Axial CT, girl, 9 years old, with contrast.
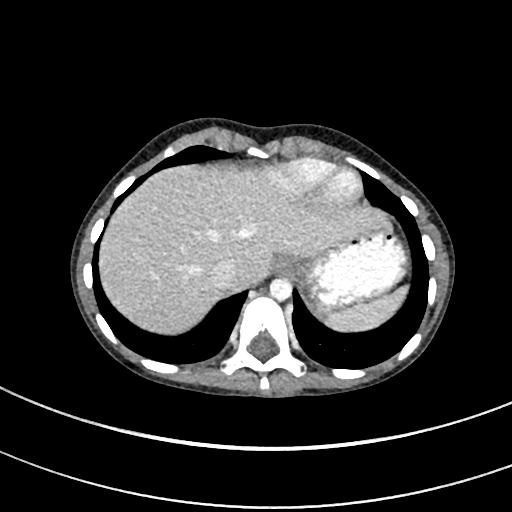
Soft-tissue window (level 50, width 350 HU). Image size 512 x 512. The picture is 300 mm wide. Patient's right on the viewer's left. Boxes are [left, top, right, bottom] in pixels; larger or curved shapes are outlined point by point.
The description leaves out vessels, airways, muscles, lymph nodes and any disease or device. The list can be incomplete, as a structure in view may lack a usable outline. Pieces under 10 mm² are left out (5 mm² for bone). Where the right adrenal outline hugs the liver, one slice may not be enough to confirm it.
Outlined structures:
Right lung: outline 94,260 99,284 109,303 131,324 150,334 163,337 186,334 200,324 221,301 242,293 245,294 245,298 227,339 216,353 189,363 159,361 125,345 104,318 94,292; outline 192,146 207,146 209,148 218,150 224,153 225,155 222,157 205,159 202,161 171,165 157,170 155,168 167,158 174,156 186,148. Liver: outline 184,165 257,168 278,196 310,212 334,217 363,204 384,214 393,227 355,233 306,258 286,251 276,252 259,281 221,295 186,330 179,333 151,331 129,319 107,296 99,270 100,249 108,224 125,199 157,172. Spinal canal: outline 258,334 268,334 275,339 277,343 277,348 273,356 269,358 258,358 250,352 249,343. Heart at outline 302,156 326,158 357,171 362,182 362,195 358,203 341,213 319,213 282,196 262,176 262,171 273,162. Esophagus at outline 280,254 288,254 296,259 298,265 293,273 285,274 278,272 274,269 274,259. Left lung: outline 363,174 379,181 413,217 427,260 427,301 417,329 397,352 366,367 331,367 310,357 296,336 292,323 295,294 310,314 327,328 344,334 359,333 378,328 391,319 405,303 412,282 413,260 406,234 391,213 368,199. Stomach at outline 381,229 393,230 403,239 408,262 405,278 382,295 321,316 313,313 298,288 296,274 300,264 344,240. Spleen: outline 405,284 409,284 409,289 402,304 393,315 373,328 362,331 343,332 327,326 320,320 320,318 338,310 389,294. The skeleton is at [83, 263, 91, 287]; [90, 219, 103, 242]; [96, 314, 116, 342]; [114, 176, 134, 196]; outline 142,360 151,360 155,362 169,364 175,366 177,369 171,373 158,372 147,368 142,363; [164, 148, 173, 156]; outline 259,297 271,299 281,309 287,329 289,353 302,363 299,367 302,372 301,375 296,376 282,367 260,371 245,365 229,374 223,371 227,366 225,361 231,358 239,348 240,326 246,306 with a hole 264,328 278,343 280,352 263,364 249,354 245,347; [248, 148, 267, 157]; [260, 377, 268, 388]; [333, 369, 363, 378]; outline 348,158 357,160 369,166 378,174 379,177 377,178 370,175 364,170 351,163 347,159; [399, 334, 420, 359]; [401, 196, 418, 215]; [422, 235, 435, 259]; [428, 278, 436, 303]. Outer skin contour at outline 204,117 225,118 256,126 315,124 338,130 381,156 427,198 451,239 455,263 453,285 435,333 407,366 383,381 345,393 281,398 238,397 199,393 157,383 124,366 101,345 84,320 72,288 70,262 80,225 106,185 149,141 172,126.